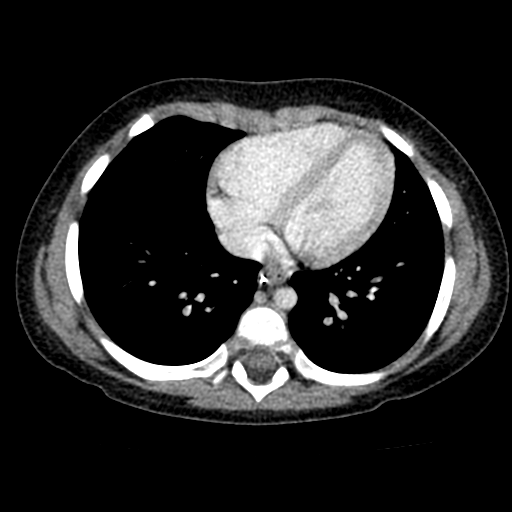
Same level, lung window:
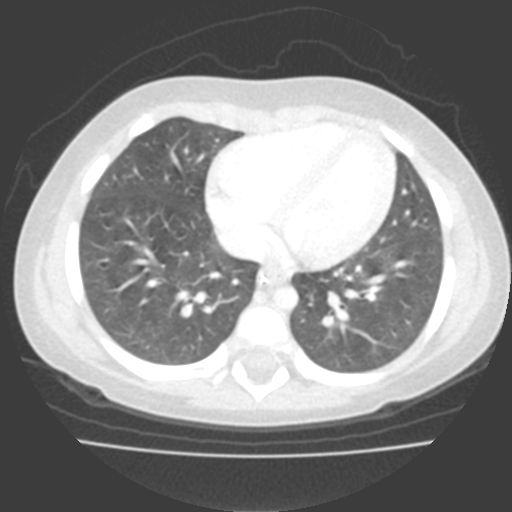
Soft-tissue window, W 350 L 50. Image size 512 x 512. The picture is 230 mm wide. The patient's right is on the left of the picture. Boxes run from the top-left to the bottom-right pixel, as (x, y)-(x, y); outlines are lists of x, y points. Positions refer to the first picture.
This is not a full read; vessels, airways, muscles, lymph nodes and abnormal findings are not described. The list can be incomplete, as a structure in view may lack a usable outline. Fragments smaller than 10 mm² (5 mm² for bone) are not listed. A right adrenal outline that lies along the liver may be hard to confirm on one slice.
Transverse CT slice, boy, 3 years old, with intravenous and oral contrast.
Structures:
Right lung at outline (174, 117) (213, 124) (240, 134) (213, 157) (205, 179) (204, 205) (218, 245) (235, 258) (255, 262) (258, 268) (251, 299) (239, 314) (231, 333) (205, 357) (189, 363) (172, 364) (157, 363) (135, 355) (115, 341) (100, 324) (84, 289) (79, 238) (84, 211) (107, 168) (137, 136) with a hole (184, 290) (191, 294) (198, 291) (206, 294) (204, 302) (195, 306) (188, 317) (180, 313) (182, 301) (178, 294). Heart at outline (324, 121) (366, 130) (389, 148) (393, 160) (391, 197) (375, 229) (355, 250) (326, 266) (285, 267) (230, 252) (220, 241) (207, 207) (207, 184) (216, 157) (241, 138). Spinal canal at (245, 348)-(275, 378). Esophagus at (257, 268)-(276, 289). The left lung is at outline (403, 159) (409, 162) (426, 188) (439, 223) (441, 273) (433, 305) (415, 338) (389, 361) (361, 371) (330, 369) (313, 360) (292, 332) (290, 318) (300, 300) (292, 279) (297, 274) (328, 271) (335, 278) (350, 283) (362, 275) (362, 265) (354, 260) (368, 248) (388, 215) (396, 190) (398, 163) with a hole (400, 259) (409, 263) (395, 270) (391, 265) with a hole (378, 273) (385, 273) (387, 277) (374, 302) (349, 300) (342, 295) (346, 287) (361, 288) (364, 286) (362, 279) with a hole (330, 289) (340, 295) (350, 315) (350, 326) (343, 332) (338, 328) (329, 331) (320, 323) (328, 310) (326, 297). The bones are at (65, 223)-(82, 301); (82, 155)-(108, 191); outline (103, 339) (111, 342) (139, 360) (161, 366) (185, 366) (200, 362) (212, 355) (222, 345) (225, 346) (227, 355) (224, 363) (207, 376) (191, 377) (187, 379) (151, 380) (138, 375) (118, 361) (107, 350) (102, 342); (130, 114)-(153, 135); (214, 373)-(223, 384); outline (237, 361) (243, 367) (248, 382) (254, 386) (263, 386) (269, 384) (272, 381) (272, 378) (275, 373) (281, 367) (283, 367) (286, 370) (288, 376) (281, 385) (268, 392) (259, 401) (257, 401) (254, 396) (233, 375) (232, 369); (239, 308)-(286, 344); outline (298, 351) (301, 351) (305, 357) (313, 364) (329, 372) (352, 375) (380, 374) (380, 376) (374, 381) (359, 385) (333, 385) (324, 383) (311, 377) (305, 376) (299, 370) (295, 362) (296, 354); (382, 128)-(412, 155); outline (450, 258) (454, 264) (455, 277) (449, 303) (438, 326) (430, 335) (428, 335) (427, 330) (438, 298) (446, 262); outline (429, 180) (434, 181) (440, 187) (448, 201) (451, 211) (451, 224) (449, 226) (440, 217) (438, 209) (430, 191) (428, 184). Skin surface at outline (182, 77) (236, 80) (327, 77) (352, 80) (398, 98) (431, 122) (455, 146) (479, 179) (510, 245) (510, 302) (483, 351) (449, 378) (416, 395) (357, 415) (279, 425) (212, 423) (145, 411) (109, 397) (47, 361) (24, 330) (15, 294) (18, 246) (29, 211) (60, 157) (96, 116) (137, 88).